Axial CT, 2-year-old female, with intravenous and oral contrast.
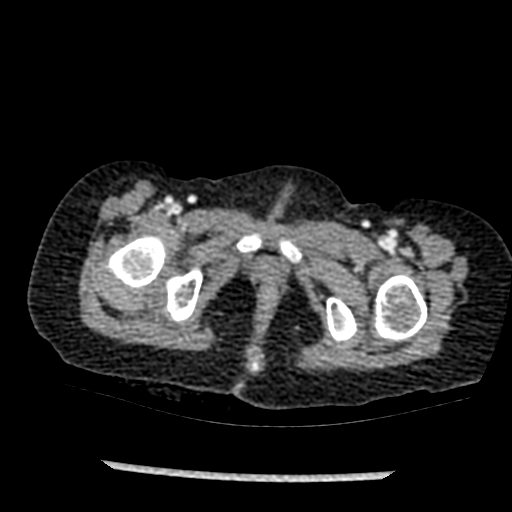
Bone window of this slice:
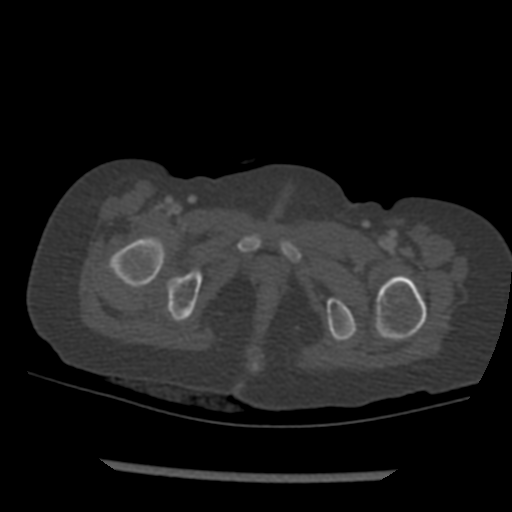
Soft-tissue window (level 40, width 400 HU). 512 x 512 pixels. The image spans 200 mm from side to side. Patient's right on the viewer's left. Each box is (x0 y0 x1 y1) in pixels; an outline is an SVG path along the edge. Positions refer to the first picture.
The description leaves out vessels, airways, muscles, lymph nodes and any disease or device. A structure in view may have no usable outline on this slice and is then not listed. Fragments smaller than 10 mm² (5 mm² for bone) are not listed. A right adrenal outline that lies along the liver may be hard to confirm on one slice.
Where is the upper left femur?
Outline M397 275L405 276L413 282L425 303L427 313L424 322L413 334L402 339H391L383 336L377 329L376 296L380 287L390 278Z.
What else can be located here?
- Upper right femur: outline M143 237H154L161 241L163 245V261L158 273L152 280L140 285H132L116 274L110 266L109 260L118 250Z
- Remaining bones: outline M194 270H197L201 274L202 278L194 308L191 314L185 319L176 320L171 316L170 312L167 309V282L174 277L184 276Z; (237 235 260 251); (280 241 301 261); outline M330 298H335L341 301L350 311L356 324V330L354 333L345 340L335 339L328 328V314L326 310L327 300Z
- Body surface (skin): outline M120 160L147 162L191 178L226 176L266 166H299L318 172L349 196L363 202L385 205L423 198L453 204L480 216L510 242L511 252L506 304L510 309L501 323L485 366L470 383L449 391L413 393L353 407L274 411L254 407L232 395L214 391H189L174 385L153 386L139 381L108 379L69 363L38 332L30 315L28 284L34 258L46 225L62 197L92 170Z